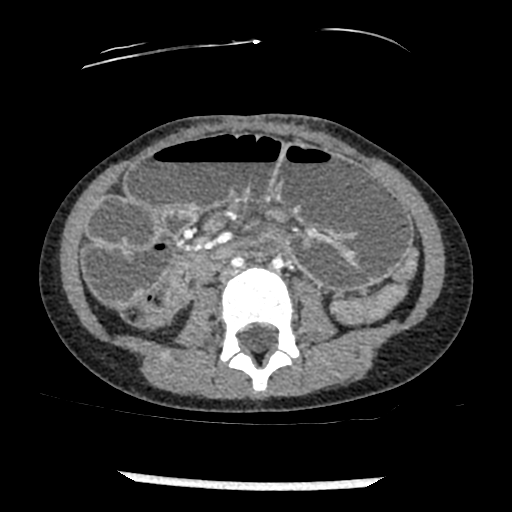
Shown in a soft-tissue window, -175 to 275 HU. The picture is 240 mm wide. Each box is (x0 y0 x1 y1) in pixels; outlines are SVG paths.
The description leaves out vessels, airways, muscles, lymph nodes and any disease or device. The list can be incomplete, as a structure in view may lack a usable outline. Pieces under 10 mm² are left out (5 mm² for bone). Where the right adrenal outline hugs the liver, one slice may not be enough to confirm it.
Axial CT image, 5 y, girl, contrast-enhanced.
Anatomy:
| Structure | Location |
|---|---|
| Small intestine | outline M234 132L310 144L345 156L372 171L396 194L412 221L411 245L399 265L377 283L340 290L315 281L282 249L260 255L230 254L223 245L246 236L261 223L279 224L290 232L303 229L301 223L274 199L238 202L203 211L199 219L177 237L187 252L173 261L156 282L116 308L104 304L87 286L80 267L81 250L90 242L84 231L85 222L97 200L104 194L122 197L125 194L121 183L127 168L148 152L186 140Z; about 76.5 cm² on this slice |
| Large intestine | outline M208 251H223L227 257L222 266L165 324L157 328H145L132 325L124 319L121 309L154 286L177 260L193 252Z; outline M413 247L418 250L415 274L407 282V290L404 297L383 317L372 322L347 324L339 321L331 314L329 305L332 300L364 298L387 285L391 281L392 275L405 261Z; about 13.7 cm² on this slice |
| Skeleton | outline M248 269L273 272L284 283L292 310L290 328L299 353L297 357L290 358V364L277 368L268 376L263 390H255L252 378L244 371L230 367V357L225 361L220 358L226 335L222 296L227 283Z with a hole M253 321L273 324L279 330L278 349L263 369H257L250 358L239 351L235 337L239 329Z |
| Outer skin contour | outline M260 114H298L335 122L389 152L418 174L448 207L467 243L472 266V292L465 319L447 349L417 376L387 391L336 405L277 413H202L163 407L129 395L82 364L64 344L47 314L40 292L39 270L50 223L69 192L90 170L146 132L184 118Z |